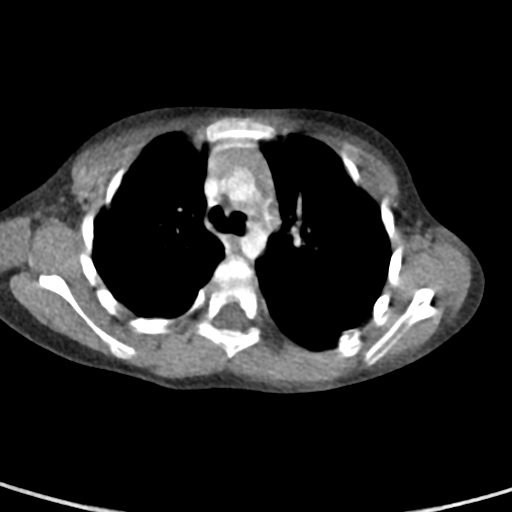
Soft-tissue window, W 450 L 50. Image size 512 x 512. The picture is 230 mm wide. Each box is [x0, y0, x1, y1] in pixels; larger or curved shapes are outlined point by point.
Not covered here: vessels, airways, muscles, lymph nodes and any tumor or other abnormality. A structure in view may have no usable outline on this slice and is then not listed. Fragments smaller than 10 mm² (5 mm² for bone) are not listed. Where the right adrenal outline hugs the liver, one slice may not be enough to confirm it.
Transverse CT slice, 5 y, female, contrast given.
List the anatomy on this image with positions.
The right lung is at outline 164,138 180,139 198,154 205,154 202,186 205,209 201,221 223,250 222,257 190,305 172,317 135,313 113,294 98,272 93,257 96,220 112,208 132,167; area 32.3 cm². The thymus is at outline 244,147 255,148 267,165 271,176 275,204 280,219 280,224 276,227 272,224 266,199 256,186 255,174 252,170 240,165 225,177 210,177 208,174 211,155 225,149; area 4.0 cm². Esophagus at [229, 237, 242, 253]. Left lung at outline 296,136 315,140 336,156 353,185 377,207 389,243 385,279 369,311 357,324 341,330 334,341 316,348 294,339 281,328 270,311 256,269 257,263 267,253 270,241 280,232 288,236 291,245 298,250 307,245 303,233 308,235 312,232 308,223 304,226 300,188 293,212 285,218 282,216 272,170 264,154 266,147 284,145; area 37.2 cm². The bone is at outline 42,275 59,276 65,282 70,293 86,317 103,332 122,344 132,348 134,353 124,357 119,356 113,352 110,345 102,339 65,298 58,293 39,285 39,278; outline 89,215 92,216 92,237 90,249 86,254 91,260 95,270 95,282 93,284 85,275 80,261 80,256 83,253 85,254 87,252 87,248 82,234 82,225 85,218; [97, 289, 116, 313]; [106, 170, 123, 201]; [131, 319, 168, 333]; [193, 290, 204, 308]; outline 204,322 207,322 219,331 227,330 239,332 241,334 247,334 253,328 258,332 258,339 254,343 238,350 233,355 229,356 222,343 215,343 209,338 199,333 198,326; [207, 118, 272, 140]; outline 232,256 235,258 241,258 251,271 251,275 246,281 246,285 250,287 255,296 255,313 252,317 249,317 241,306 240,301 232,295 226,298 226,301 210,318 208,314 212,295 223,288 214,278 216,271 220,265 226,263; [339, 332, 359, 356]; [344, 156, 358, 180]; outline 422,288 429,288 433,291 433,295 428,304 436,312 433,315 415,321 408,334 398,344 387,351 381,358 371,363 366,358 366,354 406,312 412,302 415,292; [374, 294, 388, 325]; [382, 201, 394, 237]; [389, 248, 401, 285]. The body surface (skin) is at outline 175,105 317,108 346,114 379,131 402,156 428,209 468,245 480,264 483,290 470,319 437,349 396,371 331,391 285,395 233,390 182,391 162,387 71,361 1,324 1,207 35,186 69,147 92,130 129,112.